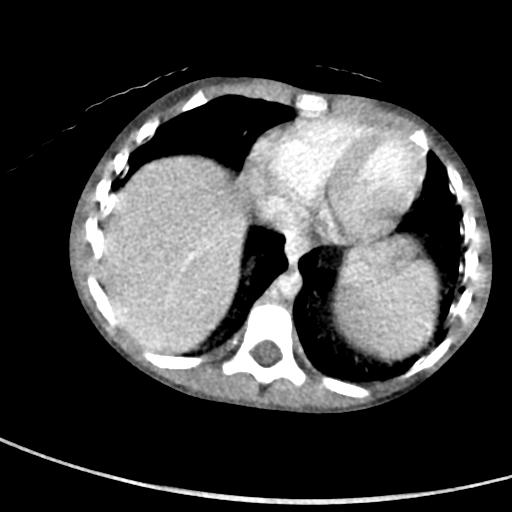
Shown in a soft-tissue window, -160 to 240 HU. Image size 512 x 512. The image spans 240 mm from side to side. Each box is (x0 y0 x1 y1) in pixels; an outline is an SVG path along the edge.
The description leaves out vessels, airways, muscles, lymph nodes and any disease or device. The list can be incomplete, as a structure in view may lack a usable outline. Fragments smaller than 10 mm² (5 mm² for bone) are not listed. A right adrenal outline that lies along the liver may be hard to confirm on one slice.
CT, axial slice, female aged 4, contrast given.
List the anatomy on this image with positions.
- Vertebral canal: (253 340 279 365)
- Right lung: outline M227 96L277 104L288 108L291 116L259 133L245 148L238 165L214 153L179 149L162 151L131 170V157L163 125L185 112Z; outline M277 239L282 241L281 251L287 264L285 268L279 272L258 295L255 296L253 295L255 277L254 275L256 272L258 262L266 255L267 247Z
- Left lung: outline M301 295L303 296L305 317L315 337L314 340L323 348L324 355L331 356L335 360L337 365L339 363H342L344 365L343 369H340L337 366L330 371L327 370L310 357L307 353L300 339V335L294 318V307L298 298Z; (300 262 313 283); outline M430 157L435 160L443 172L447 188L453 199V208L457 218L459 235L455 248L457 267L454 274L450 271V257L447 246L440 237L429 229L409 222V217L415 210L417 202L425 198L422 192L428 177V159Z
- Heart: outline M310 118L352 119L375 124L406 138L422 152L425 169L419 190L397 225L386 236L369 243L333 245L274 227L260 219L252 209L246 187V169L254 147L275 128Z
- Esophagus: (285 236 311 260)
- Liver: outline M182 156L204 159L225 170L242 186L250 213L235 288L223 317L196 348L168 355L146 349L120 328L106 297L102 260L110 217L130 179L152 162Z
- Spleen: outline M417 260L430 264L436 284V310L430 333L421 347L402 357L387 359L373 355L350 338L338 323L335 313L337 285L339 282L351 285L372 282Z
- Stomach: (340 236 414 282)
- Bone: (85 218 103 259); outline M90 276H92L95 279L106 297L107 303L116 322L113 325H111L100 311L96 301L90 292L88 285V279Z; outline M103 179L109 181V189L107 195L109 196L113 194L117 197L112 209L105 215H103L100 206V201L95 198L96 188Z; (112 150 127 173); (136 121 157 142); outline M147 351L154 354L165 356L198 358L200 359V361L196 365L189 368H161L146 358L144 354Z; (183 92 206 110); outline M267 303L280 306L289 314L292 356L305 376L299 385L284 377L263 382L258 381L246 371H237L231 374H226L223 371L224 364L235 357L244 341L252 310L256 306Z with a hole M263 339L274 341L283 356L279 362L269 368L257 364L248 353L257 342Z; (298 95 325 111); outline M325 378L334 379L362 388L367 392V394L362 397H354L338 393L324 385L323 380Z; outline M447 339H450L447 349L433 364L428 367L422 368L410 375H407L420 359L426 358Z; (409 130 427 153); (448 167 467 200); (450 290 471 320); outline M466 212L474 219L475 230L479 234L478 246H474L472 248L473 251H476L478 262L476 270L480 274L478 279L476 280H474L470 276L464 279L465 254L473 244V240L469 238L466 241L465 234L461 232V229H465L463 218Z
- Body surface (skin): outline M232 74L272 76L311 88L354 92L396 103L434 126L469 171L483 204L491 238L493 270L489 299L479 323L463 345L435 373L410 391L379 405L336 413L287 412L202 399L178 391L132 365L105 340L86 313L70 273L68 236L76 203L98 160L127 123L159 97L195 80Z